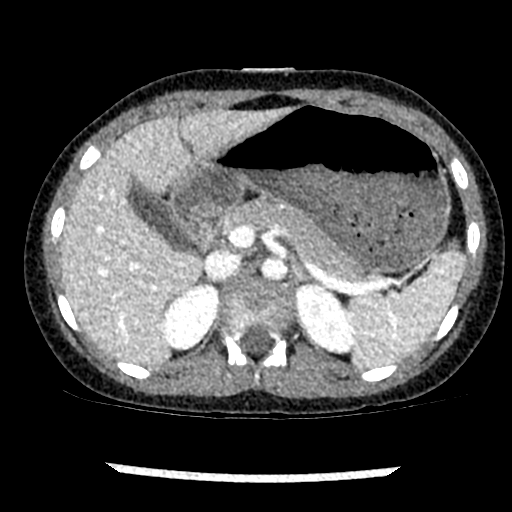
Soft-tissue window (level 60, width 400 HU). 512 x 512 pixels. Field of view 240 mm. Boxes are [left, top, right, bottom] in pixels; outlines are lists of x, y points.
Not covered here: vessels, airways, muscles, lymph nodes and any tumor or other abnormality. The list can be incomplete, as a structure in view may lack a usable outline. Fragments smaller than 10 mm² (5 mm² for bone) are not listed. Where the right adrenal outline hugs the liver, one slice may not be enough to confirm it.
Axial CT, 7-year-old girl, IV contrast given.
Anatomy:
Spinal canal: [245, 331, 269, 353]
Liver: outline 282,107 286,109 281,113 216,150 163,195 147,185 133,170 126,175 121,192 137,221 169,251 198,262 200,276 178,292 161,314 160,335 169,352 166,360 143,364 105,350 76,314 62,268 67,221 76,197 95,165 118,138 149,120 220,110
Gallbladder: outline 131,172 165,202 173,218 189,240 190,248 187,252 177,253 171,250 139,221 127,203 123,192 124,183
Spleen: outline 451,238 458,239 465,255 465,266 457,290 436,327 420,346 396,361 374,367 356,366 352,362 355,328 348,304 361,296 387,298 401,293 422,274
Stomach: outline 307,103 383,116 417,133 432,147 449,195 449,216 441,239 417,263 398,271 364,270 341,253 300,213 272,200 247,182 242,186 240,201 227,211 202,210 192,216 184,227 177,221 170,204 175,185 224,147
Pancreas: outline 254,199 265,200 294,211 350,263 365,272 365,276 359,281 349,281 330,275 315,263 304,261 288,239 286,230 281,226 263,228 251,223 242,223 229,230 229,219 234,209
Duodenum: outline 207,211 215,211 220,213 222,216 222,224 215,235 211,246 207,249 202,249 189,238 187,230 190,221 194,217
Right kidney: outline 199,285 210,285 217,290 218,308 215,319 205,335 194,346 182,350 174,349 164,337 164,316 171,304 182,293
Left kidney: outline 305,284 317,286 327,292 345,311 352,332 352,345 347,352 335,353 323,348 304,327 297,308 296,293 298,288
Skeleton: [51, 209, 65, 237]; [58, 296, 76, 327]; [80, 147, 99, 168]; [119, 362, 148, 378]; [226, 332, 245, 365]; [236, 320, 243, 326]; [265, 339, 285, 365]; [363, 365, 394, 381]; [437, 307, 457, 337]; [452, 160, 467, 187]; [468, 223, 479, 251]
Outer skin contour: outline 209,68 335,69 380,76 409,88 428,101 473,147 487,170 499,203 506,238 506,265 499,299 487,329 461,366 439,386 406,401 341,414 310,417 193,414 143,407 104,397 80,383 55,356 32,313 24,280 26,233 44,179 69,142 120,99 165,76